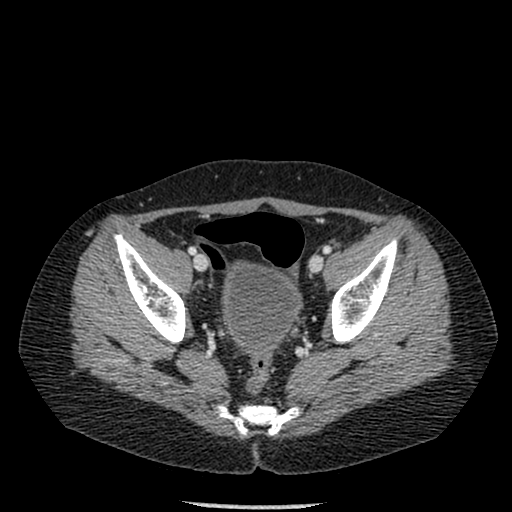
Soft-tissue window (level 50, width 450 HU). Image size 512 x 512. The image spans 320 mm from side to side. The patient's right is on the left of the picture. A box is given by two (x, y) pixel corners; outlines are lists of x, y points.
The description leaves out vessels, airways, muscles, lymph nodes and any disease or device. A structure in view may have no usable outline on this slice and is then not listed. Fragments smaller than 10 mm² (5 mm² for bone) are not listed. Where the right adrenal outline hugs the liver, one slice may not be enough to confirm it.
Axial CT image, 11-year-old boy, contrast-enhanced.
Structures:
Large intestine: outline (255, 210) (283, 214) (302, 225) (305, 246) (298, 263) (291, 269) (277, 269) (252, 245) (225, 244) (220, 251) (227, 267) (216, 273) (194, 235) (194, 227) (207, 220); (250, 354)-(270, 379). Urinary bladder: outline (240, 262) (259, 264) (280, 272) (293, 283) (299, 294) (300, 308) (294, 323) (278, 344) (264, 351) (253, 351) (239, 344) (231, 335) (226, 321) (223, 303) (226, 277) (231, 267). The rectum is at (244, 377)-(263, 395). Skeleton: outline (117, 235) (121, 235) (150, 270) (183, 302) (185, 327) (183, 337) (179, 341) (173, 342) (165, 338) (144, 315) (134, 299) (120, 259) (115, 237); outline (220, 406) (223, 406) (227, 412) (233, 417) (236, 417) (242, 409) (247, 406) (269, 406) (277, 412) (284, 412) (291, 408) (296, 408) (298, 412) (291, 419) (291, 421) (288, 423) (283, 423) (274, 434) (270, 434) (268, 431) (272, 426) (268, 421) (252, 423) (243, 422) (242, 425) (247, 430) (242, 433) (234, 426) (234, 422) (231, 419) (220, 416); outline (394, 240) (396, 251) (393, 267) (387, 289) (376, 312) (358, 334) (348, 340) (338, 341) (332, 330) (331, 306) (334, 296) (343, 285) (358, 276) (376, 255). Outer skin contour: outline (227, 159) (309, 161) (345, 170) (423, 208) (461, 245) (491, 306) (495, 343) (472, 391) (433, 438) (371, 461) (332, 471) (302, 475) (267, 472) (230, 475) (164, 465) (110, 447) (74, 431) (52, 410) (24, 363) (19, 337) (30, 292) (54, 245) (73, 222) (100, 202) (193, 166).